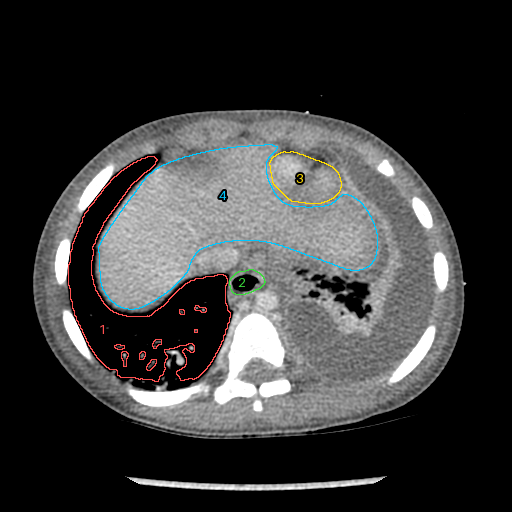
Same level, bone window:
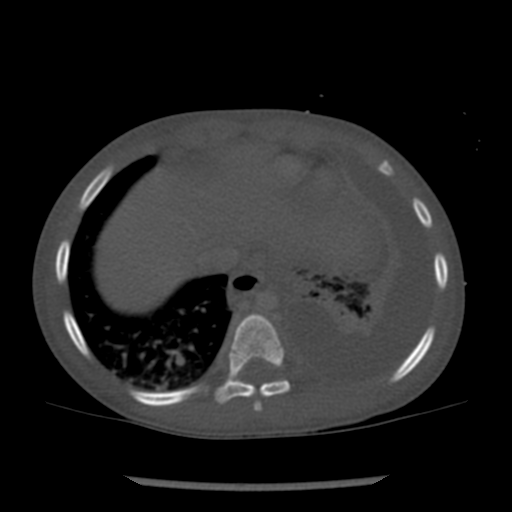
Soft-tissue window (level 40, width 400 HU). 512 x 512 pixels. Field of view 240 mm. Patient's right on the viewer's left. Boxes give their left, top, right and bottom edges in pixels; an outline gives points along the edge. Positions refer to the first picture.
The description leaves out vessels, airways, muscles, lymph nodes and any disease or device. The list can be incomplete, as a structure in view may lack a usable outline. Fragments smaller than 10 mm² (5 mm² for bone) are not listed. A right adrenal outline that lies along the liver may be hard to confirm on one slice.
Pediatric CT, axial slice, 4-year-old male, contrast-enhanced.
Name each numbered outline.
1: right lung
2: esophagus
3: heart
4: liver
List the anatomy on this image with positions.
Spinal canal at outline (254, 357) (264, 359) (267, 361) (271, 368) (271, 377) (261, 383) (250, 383) (242, 380) (239, 376) (246, 363). Right lung at outline (147, 156) (154, 156) (157, 159) (155, 164) (130, 186) (97, 235) (92, 247) (91, 274) (103, 302) (114, 312) (127, 316) (150, 315) (190, 280) (217, 274) (226, 276) (225, 302) (230, 312) (229, 322) (212, 361) (194, 379) (180, 380) (176, 374) (186, 363) (182, 350) (194, 350) (191, 343) (164, 350) (167, 355) (165, 369) (158, 381) (120, 377) (115, 369) (106, 367) (88, 345) (70, 299) (70, 251) (84, 213) (114, 176); 29.9 cm². The heart is at outline (283, 151) (297, 152) (332, 166) (340, 177) (341, 187) (339, 192) (333, 198) (321, 203) (305, 203) (288, 199) (273, 184) (269, 165) (271, 158); 6.3 cm². The esophagus is at outline (248, 269) (253, 269) (259, 272) (264, 278) (264, 284) (260, 288) (245, 294) (233, 293) (229, 285) (230, 278) (236, 272); 1.6 cm². Liver at outline (264, 144) (277, 146) (266, 162) (266, 173) (274, 192) (283, 202) (293, 206) (323, 206) (342, 194) (348, 194) (363, 204) (377, 233) (377, 250) (372, 263) (363, 269) (350, 270) (270, 242) (225, 241) (200, 249) (184, 276) (154, 301) (134, 309) (112, 302) (101, 286) (98, 246) (145, 177) (159, 166) (184, 156) (219, 148); 52.5 cm². The bones are at outline (65, 239) (69, 242) (67, 269) (65, 279) (63, 282) (59, 283) (55, 273) (55, 257) (60, 243); outline (64, 311) (68, 311) (73, 317) (89, 352) (89, 358) (81, 353) (70, 338) (63, 321); outline (110, 165) (113, 168) (107, 181) (88, 205) (82, 210) (80, 210) (78, 204) (84, 190) (102, 170); outline (199, 384) (207, 386) (207, 391) (193, 393) (183, 401) (169, 406) (149, 406) (143, 404) (137, 401) (129, 392) (130, 390) (146, 392) (169, 392) (190, 388) (193, 386) (197, 386); outline (252, 313) (261, 314) (275, 328) (284, 350) (281, 365) (275, 366) (261, 357) (252, 357) (236, 377) (243, 382) (252, 384) (256, 392) (249, 397) (236, 396) (224, 403) (219, 403) (214, 394) (228, 377) (228, 354) (233, 341) (234, 330) (242, 319); left=253, top=400, right=261, bottom=411; left=259, top=379, right=290, bottom=397; left=377, top=160, right=393, bottom=175; outline (430, 326) (433, 326) (434, 328) (434, 336) (431, 345) (425, 355) (416, 366) (402, 378) (397, 381) (391, 382) (389, 380) (393, 373) (408, 356) (418, 343) (424, 332); left=412, top=197, right=432, bottom=228; outline (438, 252) (440, 252) (445, 257) (448, 266) (448, 278) (446, 285) (442, 290) (438, 287) (436, 283) (433, 267) (434, 256). Skin surface at outline (236, 109) (303, 111) (355, 124) (399, 153) (420, 175) (441, 205) (453, 231) (461, 261) (463, 315) (459, 335) (446, 364) (437, 377) (405, 405) (370, 419) (305, 435) (243, 439) (178, 435) (130, 421) (104, 405) (67, 372) (49, 346) (34, 304) (34, 262) (48, 216) (70, 181) (108, 144) (143, 124) (189, 112).